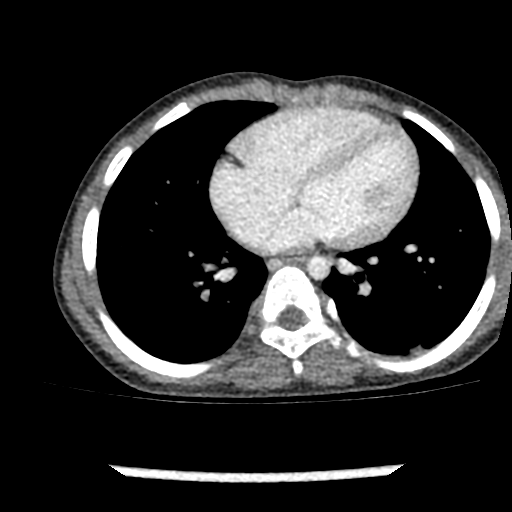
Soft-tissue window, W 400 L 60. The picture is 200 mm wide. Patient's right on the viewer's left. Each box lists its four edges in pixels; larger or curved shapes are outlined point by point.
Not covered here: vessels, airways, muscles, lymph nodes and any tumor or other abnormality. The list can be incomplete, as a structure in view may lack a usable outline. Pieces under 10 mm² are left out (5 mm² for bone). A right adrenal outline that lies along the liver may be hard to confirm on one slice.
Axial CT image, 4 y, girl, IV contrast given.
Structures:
| Label | Position |
|---|---|
| Spinal canal | left=279, top=307, right=302, bottom=328 |
| Right lung | outline (213, 102) (262, 102) (274, 107) (251, 120) (226, 141) (207, 176) (207, 199) (213, 215) (232, 242) (263, 263) (265, 280) (249, 301) (243, 324) (228, 347) (198, 361) (171, 361) (143, 349) (122, 330) (106, 306) (98, 278) (100, 217) (114, 183) (132, 155) (169, 124) with a hole (225, 249) (230, 251) (229, 257) (240, 272) (226, 284) (213, 283) (197, 264) (202, 259) (217, 262) with a hole (191, 279) (205, 279) (212, 288) (212, 299) (207, 304) (199, 300) (199, 291) (189, 283) |
| Left lung | outline (406, 121) (434, 138) (455, 159) (473, 185) (489, 234) (489, 252) (483, 280) (471, 306) (442, 339) (427, 347) (420, 341) (408, 345) (404, 353) (385, 353) (369, 349) (346, 328) (336, 301) (324, 290) (324, 282) (335, 270) (356, 286) (354, 296) (367, 298) (372, 294) (367, 268) (377, 266) (380, 259) (373, 254) (354, 262) (347, 255) (388, 239) (416, 201) (422, 164) (418, 147) (404, 126) with a hole (411, 241) (418, 243) (420, 249) (415, 254) (404, 254) (401, 248) |
| Heart | outline (305, 107) (347, 107) (373, 112) (394, 122) (409, 137) (417, 159) (416, 184) (402, 216) (379, 239) (347, 249) (261, 250) (239, 241) (216, 214) (210, 198) (210, 186) (216, 164) (227, 145) (269, 116) |
| Esophagus | left=282, top=251, right=305, bottom=262 |
| Bones | left=82, top=208, right=98, bottom=270; outline (101, 312) (125, 337) (147, 354) (173, 364) (205, 364) (209, 366) (203, 371) (189, 377) (173, 377) (149, 370) (129, 358) (114, 343) (104, 327) (100, 317); left=104, top=147, right=131, bottom=185; left=154, top=102, right=189, bottom=129; outline (291, 267) (302, 271) (311, 284) (319, 301) (323, 323) (340, 339) (337, 346) (331, 341) (333, 337) (325, 338) (310, 345) (293, 358) (262, 340) (261, 333) (266, 325) (295, 331) (309, 321) (305, 312) (292, 303) (287, 304) (274, 321) (267, 322) (262, 314) (270, 280) (276, 272); left=327, top=300, right=336, bottom=318; left=347, top=342, right=359, bottom=355; outline (491, 276) (495, 283) (494, 291) (483, 315) (466, 339) (451, 353) (430, 365) (412, 371) (395, 371) (382, 367) (377, 363) (377, 360) (384, 362) (410, 361) (436, 348) (461, 324) (472, 308) (484, 284); outline (405, 111) (416, 113) (433, 124) (451, 142) (454, 149) (453, 151) (447, 148) (415, 121) (404, 115); outline (478, 178) (483, 180) (489, 188) (498, 210) (500, 231) (496, 239) (494, 238) (490, 230) (484, 212) (484, 208) (480, 199) (480, 195) (476, 185) (476, 180) |
| Skin surface | outline (237, 72) (297, 79) (356, 76) (373, 80) (432, 107) (477, 143) (489, 159) (506, 198) (511, 233) (510, 297) (494, 340) (478, 358) (445, 377) (385, 390) (310, 397) (221, 399) (175, 397) (140, 391) (111, 374) (83, 345) (58, 304) (53, 267) (64, 220) (86, 172) (106, 144) (156, 101) (195, 82) |